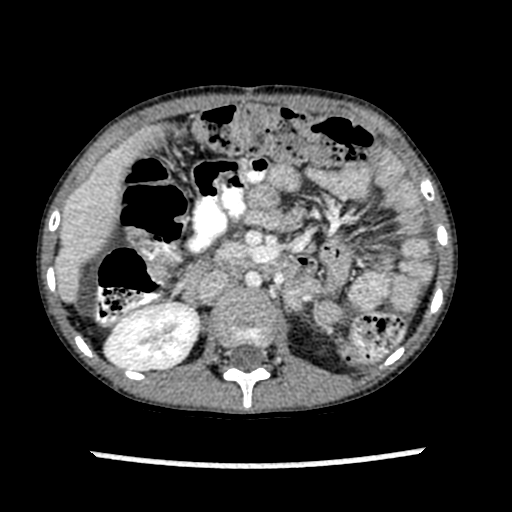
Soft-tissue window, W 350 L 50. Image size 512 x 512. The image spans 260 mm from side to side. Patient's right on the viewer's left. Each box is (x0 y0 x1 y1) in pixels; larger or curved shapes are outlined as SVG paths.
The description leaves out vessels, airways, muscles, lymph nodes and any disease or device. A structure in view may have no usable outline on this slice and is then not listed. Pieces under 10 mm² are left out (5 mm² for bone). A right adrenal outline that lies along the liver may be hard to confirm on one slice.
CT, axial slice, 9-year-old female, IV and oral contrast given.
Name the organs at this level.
Liver, large intestine, right kidney, duodenum, small intestine, pancreas and spinal canal.
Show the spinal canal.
Outline M241 345H250L257 348L260 351L262 359L258 367L252 370H242L235 367L231 363V352L236 347Z.
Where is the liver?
Outline M156 124L163 130V139L146 147L128 164L119 187L113 231L107 241L85 259L74 300L71 303L62 302L54 268L60 250L64 208L69 196L107 153L142 128Z; about 16.9 cm² on this slice.
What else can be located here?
Large intestine: outline M145 152H152L163 161L191 202V215L181 243L183 256L161 296L129 309L110 328L100 329L94 317L97 305L96 267L107 251L129 244L120 220L123 183L130 165Z; outline M234 100L283 104L309 112L347 116L373 131L378 143L376 155L366 163L345 162L326 168L315 163L281 161L256 151L223 155L204 148L192 133V116L205 108Z; outline M365 312H386L401 315L406 319V331L399 345L385 359L368 367H351L339 359L335 341L346 337L354 317Z; about 57.4 cm² on this slice
Right kidney: outline M170 301L189 306L199 321V330L185 358L167 369L136 371L117 366L105 355V341L127 314L145 306Z; about 13.1 cm² on this slice
Duodenum: outline M286 252L312 255L318 264L314 275L305 281L286 283L284 275L279 270L267 280L254 269L247 270L240 278L233 277L224 269H213L206 272L197 283L195 288V294L199 300L197 305L189 304L182 296V275L185 269L200 257L210 256L219 261L246 258L263 265Z; about 7.2 cm² on this slice
Small intestine: outline M383 145L400 159L419 196L427 221L425 234L433 251V276L409 314L379 305L347 313L338 325L330 328L320 327L314 319L316 287L322 269L319 251L325 241L344 236L353 246L350 268L337 300L339 305L344 302L360 272H392L400 267L402 252L398 229L384 207L377 187L366 199L345 203L316 183L305 181L295 190L283 192L279 200L285 209L305 208V220L300 229L273 231L237 223L222 232L200 254L187 253L185 241L190 232L195 201L191 171L201 158L235 159L258 154L280 163L334 171L345 164H370Z; about 50.5 cm² on this slice
Pancreas: outline M228 239L236 240L245 244L249 248L250 254L247 256H229L225 258L216 257L215 251L217 247L223 241Z; about 1.4 cm² on this slice
Skeleton: (47 268 55 290); (49 211 59 230); (75 336 91 356); (126 370 143 379); outline M230 368H235L244 373H250L258 368H263L269 374V376L265 379H259L253 384L250 396V405L248 407L244 406V393L240 384L235 380H227L224 378V373Z; (385 348 403 365); (421 180 433 199); (431 289 442 312); (437 226 447 245)
Outer skin contour: outline M266 84L307 86L355 96L387 113L415 143L445 192L456 230L457 275L445 316L427 346L405 370L369 395L341 405L286 413L226 414L169 409L128 399L98 380L71 355L46 315L37 283L36 246L48 198L63 172L88 141L128 108L183 88Z